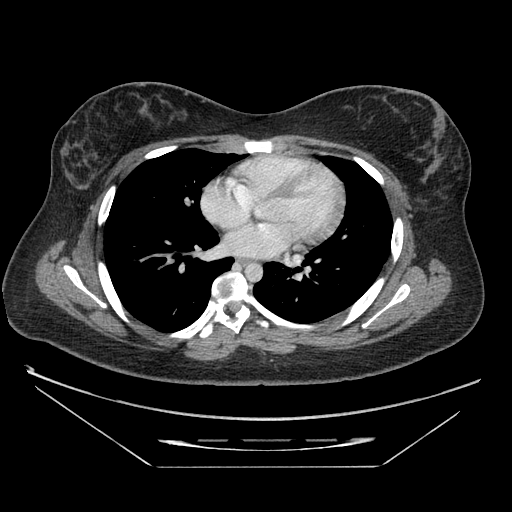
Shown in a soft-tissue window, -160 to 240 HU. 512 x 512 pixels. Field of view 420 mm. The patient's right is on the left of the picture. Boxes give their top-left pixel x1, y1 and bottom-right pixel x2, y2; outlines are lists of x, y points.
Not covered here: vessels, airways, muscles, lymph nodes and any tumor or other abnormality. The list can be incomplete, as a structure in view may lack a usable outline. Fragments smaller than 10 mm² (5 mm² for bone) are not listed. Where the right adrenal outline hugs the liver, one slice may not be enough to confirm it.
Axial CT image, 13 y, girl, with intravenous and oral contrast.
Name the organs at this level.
Spinal canal, right lung, left lung, heart, esophagus, right breast and left breast.
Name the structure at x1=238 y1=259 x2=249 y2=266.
Esophagus.
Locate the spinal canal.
Outline [229, 301, 239, 302, 242, 306, 236, 312, 230, 311, 226, 306, 226, 304].
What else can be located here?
- Right lung: outline [187, 148, 214, 154, 236, 154, 239, 158, 201, 188, 199, 209, 217, 233, 218, 241, 206, 249, 195, 243, 190, 251, 179, 253, 204, 262, 224, 258, 231, 258, 233, 262, 211, 282, 207, 304, 195, 320, 175, 331, 160, 331, 135, 317, 121, 301, 106, 265, 104, 228, 118, 188, 135, 168, 147, 160] with a hole [186, 195, 194, 201, 189, 207, 183, 203] with a hole [165, 239, 172, 244, 170, 246, 165, 244, 163, 242] with a hole [174, 250, 178, 252, 174, 257, 176, 261, 160, 270, 156, 268, 163, 263, 163, 258, 137, 261, 150, 253] with a hole [182, 261, 186, 270, 179, 274, 177, 266]
- Left lung: outline [325, 156, 354, 162, 379, 185, 391, 215, 389, 254, 372, 283, 351, 304, 317, 321, 299, 323, 285, 319, 263, 305, 254, 295, 254, 286, 263, 277, 267, 262, 278, 262, 292, 270, 292, 280, 310, 279, 312, 267, 304, 264, 306, 255, 328, 239, 340, 225, 346, 209, 346, 187, 324, 163, 322, 159] with a hole [317, 257, 322, 260, 318, 264, 314, 264, 313, 261]
- Heart: outline [259, 154, 292, 155, 315, 160, 325, 165, 344, 187, 344, 212, 336, 228, 318, 244, 287, 259, 230, 255, 221, 243, 220, 234, 200, 207, 202, 194, 213, 179, 234, 164]
- Right breast: outline [136, 82, 167, 84, 216, 103, 222, 112, 219, 130, 207, 135, 163, 139, 126, 151, 91, 197, 75, 198, 57, 190, 50, 174, 50, 154, 60, 129, 94, 96]
- Left breast: outline [358, 86, 419, 92, 431, 98, 451, 121, 465, 143, 470, 161, 467, 190, 456, 209, 438, 215, 421, 214, 413, 208, 395, 172, 372, 153, 350, 143, 291, 134, 280, 129, 278, 119, 283, 111, 328, 92]
- Bones: outline [64, 266, 69, 266, 74, 269, 83, 286, 101, 302, 104, 303, 105, 307, 102, 307, 91, 296, 75, 285, 66, 273]; outline [112, 187, 114, 188, 113, 198, 107, 216, 102, 222, 99, 223, 98, 215, 100, 207, 105, 195]; outline [100, 264, 102, 264, 107, 271, 113, 289, 119, 300, 121, 310, 126, 320, 123, 319, 116, 312, 104, 292, 98, 273, 98, 266]; outline [169, 146, 175, 147, 170, 151, 167, 151, 155, 157, 146, 157, 146, 155, 152, 150]; outline [219, 299, 223, 299, 226, 302, 223, 305, 222, 309, 223, 312, 228, 316, 229, 318, 226, 320, 229, 322, 233, 323, 237, 320, 236, 313, 240, 310, 242, 306, 245, 306, 249, 310, 249, 315, 243, 322, 237, 333, 231, 328, 217, 321, 215, 319, 216, 312, 214, 311, 203, 326, 211, 326, 211, 332, 205, 337, 202, 337, 200, 335, 202, 331, 201, 329, 189, 337, 178, 337, 173, 335, 174, 333, 183, 330, 194, 323, 206, 310, 210, 301, 217, 304]; x1=212 y1=279 x2=220 y2=294; outline [233, 272, 239, 272, 244, 277, 248, 286, 246, 293, 268, 311, 286, 322, 294, 324, 296, 326, 307, 327, 279, 325, 265, 316, 250, 302, 243, 299, 229, 300, 233, 293, 232, 285, 235, 279, 234, 277, 229, 277, 229, 275]; outline [252, 141, 268, 141, 271, 143, 271, 150, 269, 152, 255, 151, 251, 153, 246, 149, 245, 143]; outline [380, 279, 383, 280, 383, 282, 380, 290, 373, 301, 355, 319, 345, 323, 354, 304]; outline [356, 157, 362, 159, 375, 168, 381, 175, 383, 182, 379, 182, 368, 173, 354, 159]; outline [404, 284, 407, 284, 410, 289, 409, 293, 405, 298, 385, 309, 365, 327, 363, 327, 363, 324, 382, 310, 391, 301, 398, 289]; outline [398, 219, 402, 223, 403, 239, 401, 250, 395, 260, 391, 242, 394, 225]
- Skin surface: outline [129, 82, 172, 84, 251, 114, 279, 112, 330, 90, 363, 84, 405, 88, 432, 98, 457, 127, 471, 162, 465, 223, 481, 271, 484, 293, 483, 307, 473, 328, 447, 349, 396, 371, 356, 381, 302, 387, 217, 387, 148, 381, 107, 371, 17, 332, 8, 318, 1, 281, 20, 238, 46, 197, 54, 138, 61, 126, 89, 98]